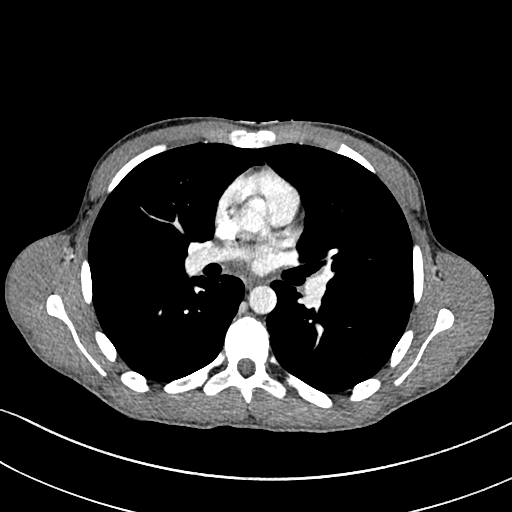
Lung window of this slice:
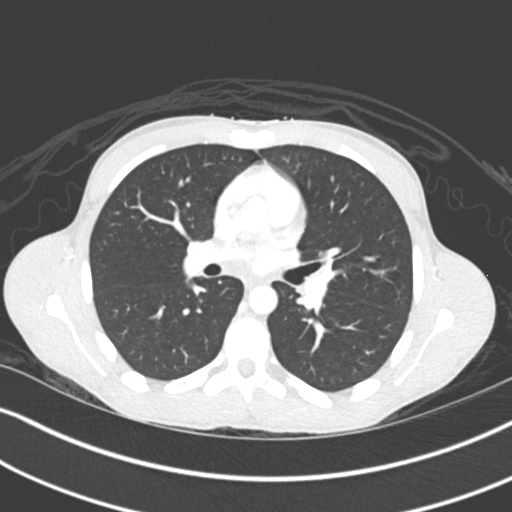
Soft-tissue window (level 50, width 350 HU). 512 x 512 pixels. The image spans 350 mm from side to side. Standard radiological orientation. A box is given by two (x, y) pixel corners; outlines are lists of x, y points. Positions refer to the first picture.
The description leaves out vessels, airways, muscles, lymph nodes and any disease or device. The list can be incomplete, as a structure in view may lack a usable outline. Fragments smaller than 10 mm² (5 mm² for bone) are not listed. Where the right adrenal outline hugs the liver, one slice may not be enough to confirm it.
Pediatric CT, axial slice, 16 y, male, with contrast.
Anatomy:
Vertebral canal at (237, 358)-(255, 375). Right lung: outline (191, 144) (226, 144) (255, 151) (258, 162) (235, 176) (217, 200) (213, 236) (204, 241) (190, 241) (183, 259) (183, 270) (189, 279) (205, 276) (204, 269) (209, 264) (216, 264) (221, 276) (233, 276) (241, 281) (243, 296) (225, 330) (219, 352) (204, 366) (182, 377) (161, 381) (135, 371) (104, 332) (92, 298) (88, 245) (104, 203) (129, 172) (157, 154) with a hole (139, 205) (148, 213) (169, 221) (177, 212) (186, 234) (181, 234) (171, 224) (149, 218) with a hole (194, 285) (202, 287) (205, 291) (196, 294) (192, 287); area 121.8 cm². Left lung: outline (282, 144) (322, 148) (345, 156) (368, 170) (394, 198) (411, 236) (413, 299) (403, 332) (387, 360) (375, 373) (333, 393) (309, 385) (280, 364) (272, 350) (266, 324) (266, 318) (278, 302) (271, 284) (281, 280) (284, 271) (302, 264) (297, 244) (304, 231) (306, 211) (300, 193) (265, 161) (260, 163) (258, 160) (261, 148) with a hole (332, 247) (339, 250) (332, 262) (335, 274) (326, 286) (318, 311) (308, 310) (297, 302) (300, 294) (295, 286) (322, 265) (321, 258) with a hole (315, 322) (320, 323) (324, 328) (317, 345) (315, 344) (317, 333) (313, 325); area 118.5 cm². The heart is at outline (254, 166) (267, 166) (287, 181) (296, 190) (304, 213) (301, 233) (295, 244) (297, 261) (268, 275) (230, 269) (222, 260) (215, 238) (216, 211) (222, 194) (238, 176); area 36.3 cm². Esophagus at (246, 276)-(269, 289); area 1.1 cm². Bone: outline (54, 294) (60, 297) (66, 315) (71, 322) (80, 343) (93, 360) (105, 372) (105, 375) (102, 375) (97, 370) (78, 347) (67, 324) (62, 319) (50, 315) (47, 312) (47, 299); (81, 261)-(91, 302); outline (97, 332) (103, 334) (115, 349) (115, 358) (113, 361) (108, 359) (100, 349) (96, 340); outline (156, 146) (163, 146) (164, 148) (161, 151) (154, 153) (141, 160) (133, 166) (112, 189) (108, 189) (111, 181) (116, 174) (129, 161) (143, 152); (121, 371)-(147, 391); outline (220, 354) (223, 356) (223, 359) (220, 363) (212, 366) (207, 371) (206, 378) (200, 385) (197, 385) (185, 391) (175, 393) (169, 393) (164, 389) (167, 384) (188, 376) (207, 366); outline (242, 318) (257, 321) (265, 329) (268, 342) (267, 356) (264, 362) (265, 372) (285, 389) (281, 397) (277, 397) (262, 387) (254, 387) (251, 390) (251, 398) (248, 402) (242, 395) (241, 389) (234, 385) (225, 387) (213, 395) (208, 395) (204, 391) (204, 386) (228, 366) (229, 362) (225, 349) (226, 335) (231, 325) with a hole (242, 357) (248, 357) (255, 362) (255, 373) (248, 378) (243, 378) (236, 368) (238, 360); (231, 130)-(275, 147); outline (290, 376) (297, 378) (310, 387) (326, 395) (330, 400) (331, 404) (328, 407) (322, 407) (302, 397) (298, 389) (289, 382); outline (342, 144) (362, 156) (373, 168) (373, 171) (355, 159) (342, 153) (339, 153) (338, 150); (351, 379)-(379, 401); outline (408, 331) (412, 333) (411, 342) (403, 357) (393, 366) (391, 364) (392, 353) (402, 336); outline (442, 308) (449, 310) (453, 315) (454, 319) (452, 324) (448, 328) (439, 331) (428, 341) (418, 362) (402, 381) (396, 384) (394, 382) (414, 362) (420, 348) (432, 332) (437, 319) (437, 315); (413, 246)-(423, 301). Body surface (skin): outline (188, 116) (251, 122) (324, 122) (363, 132) (394, 150) (417, 177) (435, 237) (472, 264) (489, 286) (493, 319) (477, 351) (446, 383) (380, 420) (364, 427) (326, 433) (232, 426) (199, 429) (142, 421) (120, 413) (46, 364) (29, 346) (6, 306) (2, 290) (12, 263) (27, 246) (62, 230) (74, 220) (92, 171) (110, 147) (148, 124).